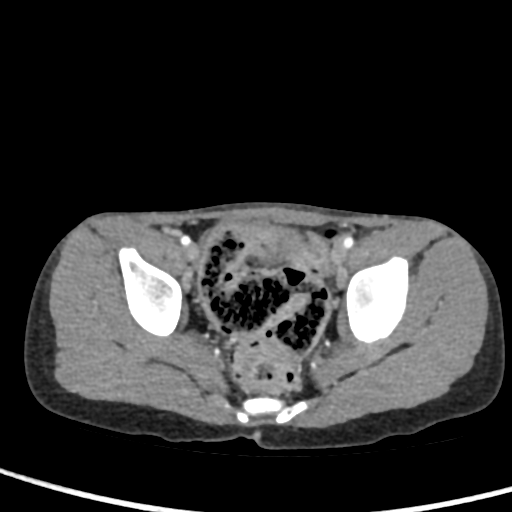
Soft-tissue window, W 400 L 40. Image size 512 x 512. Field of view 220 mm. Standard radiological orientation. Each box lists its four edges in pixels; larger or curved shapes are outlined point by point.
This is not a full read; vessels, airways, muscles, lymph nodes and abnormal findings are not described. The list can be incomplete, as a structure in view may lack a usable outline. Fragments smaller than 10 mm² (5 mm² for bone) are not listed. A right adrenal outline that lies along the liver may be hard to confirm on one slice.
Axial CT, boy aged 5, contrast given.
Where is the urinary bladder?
Outline (287, 230) (292, 230) (297, 233) (301, 241) (301, 245) (298, 249) (287, 255) (278, 256) (274, 253) (272, 249) (274, 240) (278, 235).
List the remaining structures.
- Large intestine: outline (229, 224) (264, 225) (277, 231) (241, 262) (243, 272) (261, 272) (299, 264) (315, 273) (326, 285) (331, 299) (329, 317) (321, 335) (303, 357) (297, 358) (267, 342) (260, 336) (262, 331) (248, 338) (236, 338) (221, 333) (209, 321) (198, 294) (200, 263) (212, 231) with a hole (297, 296) (303, 299) (302, 303) (264, 332); left=321, top=227, right=339, bottom=242
- Rectum: outline (250, 339) (260, 340) (275, 350) (298, 360) (302, 370) (300, 383) (295, 388) (279, 394) (253, 391) (236, 383) (230, 373) (228, 353) (235, 346)
- Bones: outline (122, 248) (133, 248) (145, 262) (168, 274) (179, 285) (181, 291) (179, 317) (169, 334) (160, 336) (149, 332) (132, 315) (128, 306) (119, 258); left=238, top=414, right=245, bottom=420; left=244, top=398, right=281, bottom=413; left=276, top=402, right=306, bottom=422; outline (393, 257) (400, 257) (407, 262) (407, 292) (403, 313) (387, 336) (371, 342) (360, 340) (354, 335) (349, 323) (346, 300) (348, 286) (358, 272) (384, 264)
- Skin surface: outline (238, 202) (287, 202) (420, 216) (437, 221) (462, 236) (489, 267) (499, 293) (508, 361) (495, 396) (474, 413) (415, 433) (357, 447) (308, 450) (272, 450) (244, 441) (172, 442) (101, 429) (60, 416) (45, 407) (27, 380) (24, 338) (36, 282) (61, 239) (83, 220) (105, 212) (181, 210)